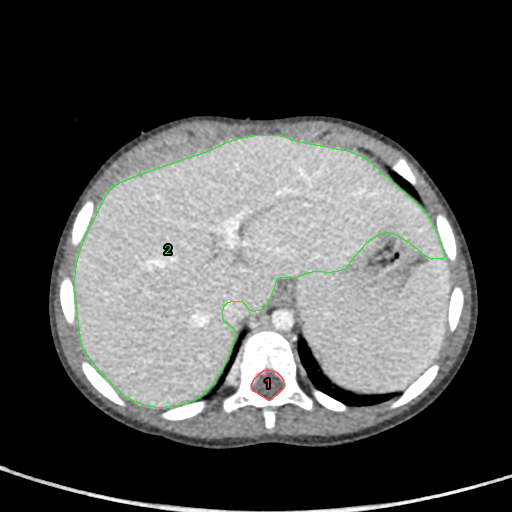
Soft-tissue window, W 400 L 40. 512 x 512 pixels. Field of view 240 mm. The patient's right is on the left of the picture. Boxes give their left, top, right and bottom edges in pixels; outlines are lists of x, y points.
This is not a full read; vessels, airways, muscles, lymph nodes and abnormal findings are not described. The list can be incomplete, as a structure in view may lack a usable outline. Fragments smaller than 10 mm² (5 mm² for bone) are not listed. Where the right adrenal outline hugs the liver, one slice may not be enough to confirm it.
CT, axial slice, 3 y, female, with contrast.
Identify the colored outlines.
1: spinal canal
2: liver
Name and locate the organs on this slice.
Spinal canal: outline (266, 369) (277, 372) (283, 379) (282, 389) (270, 400) (253, 391) (251, 388) (251, 383) (253, 379) (260, 372). Left lung: outline (300, 347) (302, 347) (306, 351) (316, 371) (332, 389) (348, 396) (355, 396) (359, 398) (369, 397) (382, 399) (377, 402) (365, 405) (353, 405) (345, 403) (325, 393) (314, 384) (308, 375) (308, 372) (302, 363) (300, 357); 1.9 cm². The esophagus is at outline (285, 279) (292, 280) (295, 293) (295, 301) (292, 305) (289, 306) (278, 306) (273, 303) (272, 297) (277, 291) (277, 281); 1.2 cm². The liver is at outline (252, 135) (280, 135) (364, 157) (425, 211) (445, 257) (431, 259) (397, 235) (386, 232) (367, 242) (345, 269) (280, 277) (264, 308) (252, 311) (241, 301) (231, 301) (223, 307) (223, 320) (235, 330) (235, 336) (221, 372) (202, 395) (187, 403) (165, 407) (133, 401) (105, 378) (81, 344) (74, 276) (84, 237) (102, 200) (114, 185) (225, 142); 122.5 cm². The spleen is at outline (432, 260) (443, 261) (448, 271) (445, 329) (432, 363) (412, 382) (395, 390) (364, 392) (336, 383) (327, 374) (305, 335) (297, 281) (307, 274) (323, 273) (366, 294) (384, 296) (400, 291) (418, 266); 31.3 cm². The stomach is at outline (385, 234) (396, 236) (426, 260) (414, 268) (400, 289) (383, 294) (370, 293) (330, 275) (348, 269) (372, 240); 7.2 cm². Bones: outline (66, 279) (70, 281) (73, 288) (74, 315) (73, 320) (71, 322) (69, 322) (66, 319) (60, 301) (60, 288) (63, 281); outline (88, 202) (90, 202) (93, 207) (92, 215) (81, 239) (75, 244) (72, 241) (72, 231) (74, 223) (78, 214); outline (84, 363) (89, 364) (110, 385) (123, 404) (116, 403) (106, 397) (91, 383) (84, 373) (82, 367); outline (195, 402) (202, 402) (203, 407) (200, 411) (190, 417) (179, 420) (172, 420) (164, 417) (163, 415) (174, 408); outline (262, 331) (275, 332) (289, 344) (295, 364) (295, 382) (311, 401) (310, 409) (289, 401) (281, 405) (246, 404) (230, 411) (225, 410) (224, 402) (233, 396) (240, 387) (240, 364) (243, 361) (244, 347) (253, 335) with a hole (266, 365) (272, 367) (285, 382) (284, 389) (271, 400) (264, 399) (249, 388) (254, 376); left=264, top=411, right=274, bottom=428; left=315, top=391, right=344, bottom=411; outline (433, 366) (437, 366) (437, 371) (431, 382) (420, 393) (409, 401) (393, 407) (393, 404) (404, 394) (405, 391) (419, 377); left=394, top=159, right=415, bottom=183; outline (438, 216) (443, 217) (451, 228) (456, 248) (455, 256) (453, 259) (451, 259) (448, 256) (443, 247) (437, 228); outline (456, 288) (458, 288) (462, 293) (463, 303) (458, 322) (455, 328) (452, 330) (450, 328) (448, 320) (448, 312) (451, 295). The skin surface is at outline (188, 116) (341, 118) (380, 132) (402, 146) (419, 163) (443, 195) (461, 229) (477, 288) (477, 319) (467, 354) (447, 386) (426, 407) (386, 431) (346, 445) (298, 447) (267, 442) (218, 451) (188, 447) (125, 425) (99, 409) (74, 384) (56, 350) (48, 311) (52, 266) (66, 221) (90, 179) (119, 148) (148, 130).